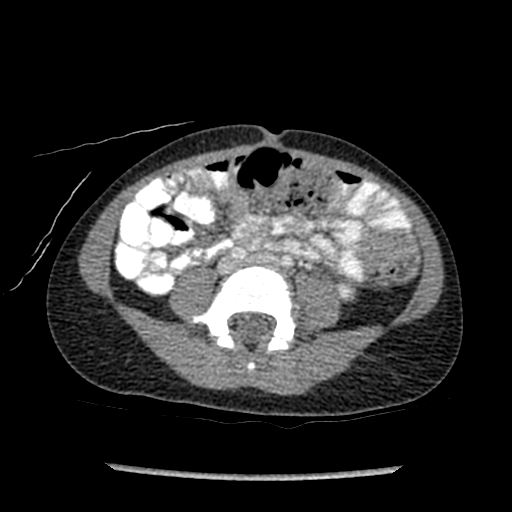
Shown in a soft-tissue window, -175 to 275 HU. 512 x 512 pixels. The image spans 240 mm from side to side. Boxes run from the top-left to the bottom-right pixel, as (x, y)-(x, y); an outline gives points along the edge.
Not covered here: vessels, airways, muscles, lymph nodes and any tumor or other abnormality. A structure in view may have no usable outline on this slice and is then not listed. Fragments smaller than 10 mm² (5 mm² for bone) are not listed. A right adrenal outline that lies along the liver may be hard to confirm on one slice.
Axial CT image, 3-year-old girl, with intravenous and oral contrast.
Structures:
Small bowel: outline (244, 150) (234, 170) (233, 181) (248, 193) (268, 190) (271, 211) (275, 214) (309, 213) (331, 206) (339, 196) (338, 181) (331, 166) (352, 171) (383, 185) (404, 206) (411, 217) (412, 227) (371, 225) (360, 232) (357, 257) (361, 284) (353, 303) (339, 299) (332, 273) (305, 257) (263, 249) (232, 246) (213, 261) (182, 271) (170, 290) (159, 296) (146, 294) (136, 283) (118, 273) (113, 258) (118, 223) (123, 204) (131, 201) (136, 191) (168, 172); (281, 150)-(306, 173)
Large bowel: (238, 147)-(282, 189); (273, 163)-(336, 211); outline (372, 229) (408, 230) (415, 235) (421, 249) (421, 268) (417, 277) (406, 283) (388, 288) (376, 288) (366, 282) (361, 266) (360, 243) (364, 233)
Bone: outline (249, 267) (273, 270) (287, 285) (291, 303) (289, 315) (294, 327) (286, 349) (271, 351) (268, 349) (277, 321) (267, 313) (249, 310) (233, 313) (226, 321) (228, 335) (233, 342) (232, 347) (218, 345) (218, 337) (211, 334) (207, 324) (193, 320) (194, 316) (201, 316) (207, 312) (230, 276) (239, 269)
Body surface (skin): outline (232, 124) (274, 131) (307, 130) (345, 140) (389, 167) (430, 207) (445, 232) (455, 260) (461, 292) (462, 333) (453, 364) (428, 393) (401, 405) (351, 415) (252, 415) (108, 391) (82, 377) (63, 357) (50, 331) (46, 296) (52, 263) (75, 222) (114, 180) (156, 149) (192, 132)